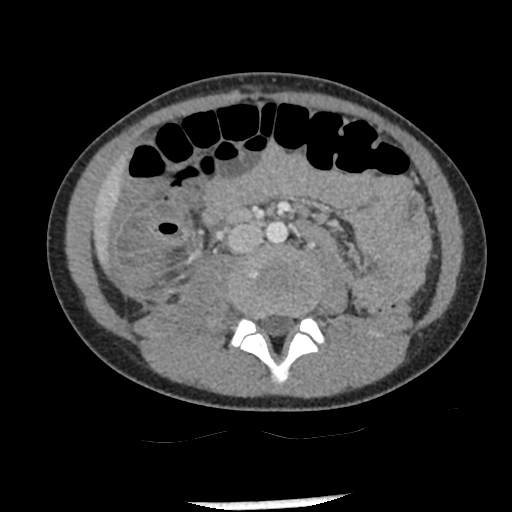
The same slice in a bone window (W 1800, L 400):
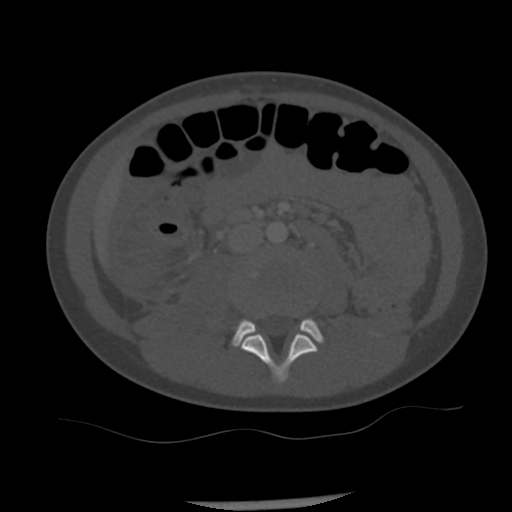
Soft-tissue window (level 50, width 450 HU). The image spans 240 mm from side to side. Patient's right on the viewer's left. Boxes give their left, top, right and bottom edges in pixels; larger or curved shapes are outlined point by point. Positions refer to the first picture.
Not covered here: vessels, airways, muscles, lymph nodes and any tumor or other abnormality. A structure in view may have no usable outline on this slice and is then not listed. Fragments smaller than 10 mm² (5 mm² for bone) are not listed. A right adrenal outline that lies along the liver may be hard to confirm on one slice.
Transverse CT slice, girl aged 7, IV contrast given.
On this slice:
| Label | Position |
|---|---|
| Liver | outline (125, 150) (128, 152) (128, 155) (123, 166) (109, 221) (106, 276) (96, 253) (93, 234) (93, 216) (100, 189) (118, 158) |
| Small intestine | outline (257, 135) (265, 137) (284, 152) (295, 153) (315, 171) (337, 172) (346, 176) (410, 177) (424, 200) (431, 234) (431, 253) (424, 286) (409, 300) (400, 296) (385, 297) (375, 302) (366, 314) (358, 312) (346, 283) (326, 264) (317, 244) (312, 239) (304, 239) (294, 224) (301, 218) (327, 230) (335, 239) (352, 274) (357, 278) (366, 275) (372, 266) (356, 243) (352, 226) (319, 199) (294, 196) (260, 205) (238, 206) (216, 227) (204, 226) (190, 207) (202, 187) (217, 175) (214, 148) (221, 141) (239, 144) |
| Large intestine | outline (258, 99) (285, 101) (366, 118) (386, 138) (407, 152) (411, 168) (402, 175) (346, 174) (334, 169) (321, 171) (309, 166) (295, 151) (284, 149) (262, 134) (240, 142) (222, 139) (211, 150) (216, 174) (200, 187) (187, 208) (189, 233) (186, 239) (165, 258) (163, 275) (153, 292) (143, 300) (129, 297) (112, 279) (109, 241) (114, 209) (132, 148) (160, 124) (183, 114); left=372, top=298, right=410, bottom=316 |
| Bones | outline (244, 319) (255, 325) (256, 329) (254, 333) (258, 333) (262, 336) (270, 357) (278, 366) (287, 357) (289, 346) (297, 333) (306, 335) (316, 346) (317, 351) (298, 356) (287, 368) (286, 378) (279, 381) (271, 368) (255, 354) (243, 350) (238, 345) (235, 346) (232, 344) (236, 329) (239, 323); left=299, top=318, right=323, bottom=343 |
| Skin surface | outline (242, 72) (314, 76) (343, 84) (377, 100) (433, 140) (457, 167) (473, 194) (481, 215) (486, 246) (484, 280) (473, 314) (461, 335) (438, 361) (381, 396) (346, 407) (313, 411) (243, 411) (183, 401) (136, 383) (106, 364) (81, 339) (60, 305) (48, 268) (47, 230) (58, 189) (76, 159) (106, 129) (156, 96) (204, 78) |